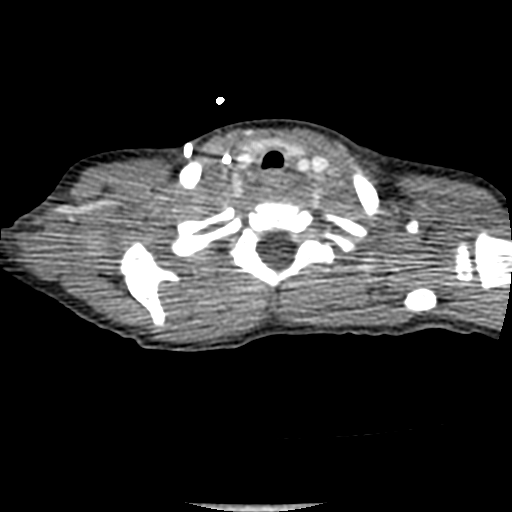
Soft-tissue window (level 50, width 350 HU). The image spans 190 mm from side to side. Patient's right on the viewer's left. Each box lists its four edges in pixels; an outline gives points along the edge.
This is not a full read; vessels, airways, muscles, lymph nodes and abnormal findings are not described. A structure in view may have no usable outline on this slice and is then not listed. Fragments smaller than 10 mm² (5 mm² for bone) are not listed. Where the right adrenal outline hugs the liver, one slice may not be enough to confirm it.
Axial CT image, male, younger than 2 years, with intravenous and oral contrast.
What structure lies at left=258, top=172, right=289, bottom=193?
Esophagus.
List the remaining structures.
- Spinal canal: left=258, top=228, right=297, bottom=267
- Bones: outline (135, 243) (139, 243) (143, 246) (158, 268) (166, 272) (171, 272) (178, 278) (176, 280) (162, 279) (157, 284) (157, 297) (165, 313) (163, 322) (160, 325) (154, 323) (149, 310) (132, 295) (126, 282) (126, 276) (121, 270) (121, 260) (128, 249); outline (229, 208) (233, 210) (233, 217) (238, 218) (241, 224) (236, 231) (212, 238) (202, 248) (189, 255) (181, 256) (173, 250) (173, 245) (180, 238) (178, 226) (181, 223) (189, 220) (199, 222) (211, 220); left=179, top=166, right=201, bottom=188; outline (264, 203) (289, 204) (296, 206) (299, 213) (306, 211) (311, 216) (311, 221) (299, 232) (275, 226) (259, 232) (254, 231) (258, 239) (255, 243) (255, 251) (258, 257) (279, 278) (274, 284) (266, 282) (247, 271) (241, 271) (242, 268) (234, 262) (234, 257) (231, 253) (243, 231) (251, 228) (249, 222) (250, 213) (255, 213) (256, 206); outline (307, 240) (315, 240) (322, 245) (327, 244) (331, 248) (334, 257) (329, 263) (325, 261) (316, 262) (313, 261) (310, 257) (308, 257) (303, 261) (303, 265) (296, 270) (296, 273) (283, 276) (282, 273) (289, 269) (294, 263) (299, 247); left=326, top=234, right=351, bottom=251; left=329, top=216, right=365, bottom=236; left=354, top=176, right=377, bottom=214; left=405, top=288, right=435, bottom=310; left=455, top=245, right=472, bottom=280; left=475, top=233, right=511, bottom=288
- Skin surface: outline (256, 119) (312, 122) (388, 154) (463, 170) (491, 184) (510, 204) (507, 209) (511, 232) (511, 282) (507, 300) (510, 309) (499, 325) (481, 334) (428, 330) (383, 336) (284, 335) (226, 349) (168, 351) (145, 347) (102, 329) (1, 273) (1, 228) (37, 204) (80, 160) (110, 150) (176, 144) (227, 124)